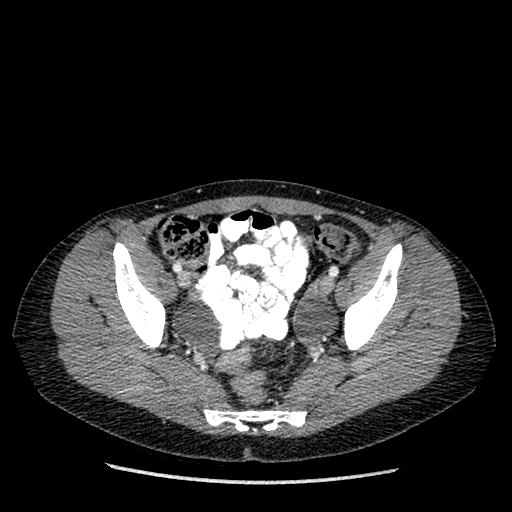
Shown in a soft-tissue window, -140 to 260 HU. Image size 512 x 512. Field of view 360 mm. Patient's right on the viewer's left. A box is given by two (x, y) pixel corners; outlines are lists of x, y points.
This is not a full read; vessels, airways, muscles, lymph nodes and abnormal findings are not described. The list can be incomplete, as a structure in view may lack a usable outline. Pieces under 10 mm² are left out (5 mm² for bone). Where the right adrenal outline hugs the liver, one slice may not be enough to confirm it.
CT, axial slice, girl aged 16, with intravenous and oral contrast.
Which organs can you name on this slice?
Small intestine, large intestine, rectum and gonads (ovaries).
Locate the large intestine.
At (157, 213)-(209, 273); (214, 344)-(253, 374); (305, 222)-(358, 264).
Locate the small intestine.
Outline (245, 208) (291, 222) (303, 239) (308, 263) (305, 277) (286, 315) (285, 336) (282, 339) (269, 336) (248, 338) (224, 349) (220, 322) (195, 284) (210, 265) (208, 223).
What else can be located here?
- Rectum: (229, 370)-(266, 405)
- Gonads (ovaries): (173, 299)-(219, 357); (293, 290)-(338, 341)
- Skeleton: outline (118, 243) (124, 245) (127, 249) (141, 283) (161, 302) (164, 308) (163, 333) (161, 341) (155, 347) (146, 345) (135, 332) (118, 299) (113, 258) (114, 247); outline (205, 409) (216, 409) (222, 412) (242, 412) (249, 410) (279, 410) (283, 412) (304, 411) (306, 414) (304, 423) (302, 425) (295, 426) (286, 421) (279, 421) (277, 423) (278, 426) (274, 430) (266, 430) (263, 427) (267, 424) (270, 424) (274, 420) (273, 419) (261, 421) (249, 421) (246, 419) (241, 419) (241, 423) (247, 426) (248, 429) (245, 431) (239, 431) (236, 429) (235, 424) (230, 421) (223, 421) (217, 425) (211, 425) (206, 419) (204, 413); outline (398, 244) (401, 247) (402, 257) (396, 277) (397, 293) (391, 308) (376, 328) (373, 337) (358, 349) (351, 349) (346, 344) (344, 337) (346, 311) (372, 288) (386, 255)
- Outer skin contour: outline (237, 179) (279, 180) (322, 188) (399, 212) (426, 228) (466, 266) (491, 314) (493, 348) (472, 390) (439, 415) (396, 437) (343, 455) (291, 463) (228, 463) (161, 453) (101, 431) (48, 401) (34, 383) (14, 337) (14, 321) (22, 294) (45, 256) (70, 233) (103, 212) (201, 184)